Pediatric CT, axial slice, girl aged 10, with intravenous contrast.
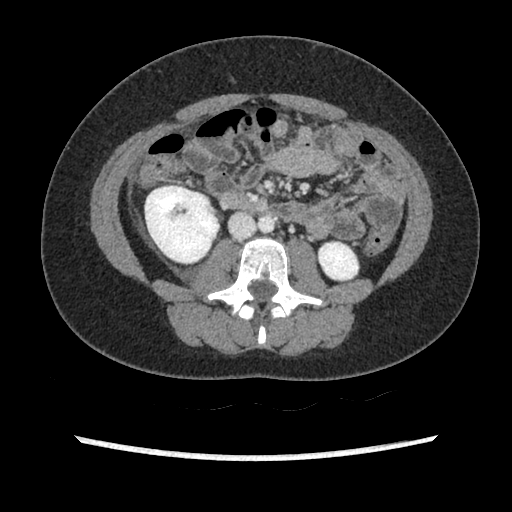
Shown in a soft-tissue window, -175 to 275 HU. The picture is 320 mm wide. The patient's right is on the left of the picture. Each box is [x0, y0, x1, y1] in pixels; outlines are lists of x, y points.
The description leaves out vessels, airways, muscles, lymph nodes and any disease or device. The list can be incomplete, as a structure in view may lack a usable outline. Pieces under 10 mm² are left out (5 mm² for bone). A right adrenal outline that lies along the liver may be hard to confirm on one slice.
Outlined structures:
Large intestine at outline 170,132 177,132 184,138 184,144 179,155 188,171 185,175 170,177 155,185 143,187 137,181 137,171 144,152 155,140; outline 261,106 269,106 279,111 285,112 289,116 289,118 287,120 278,119 271,125 261,128 253,127 243,122 242,120 246,114 255,108; outline 373,229 393,233 395,235 382,252 377,255 368,255 365,253 365,244 369,232. Right kidney at outline 166,185 181,186 206,195 219,222 219,229 209,251 196,262 180,264 172,261 156,246 148,231 144,215 146,197 152,190. Small intestine at outline 235,107 246,109 240,121 257,130 268,128 278,120 308,127 337,121 356,126 387,157 401,177 405,201 397,230 371,227 355,240 331,235 315,239 297,223 287,223 269,212 268,206 274,202 312,202 347,187 363,172 351,158 332,176 300,178 270,172 246,191 231,192 222,197 212,195 204,185 204,176 190,169 186,163 182,150 205,117. Duodenum: outline 235,194 246,195 248,200 256,208 257,212 250,213 242,209 230,207 225,199 228,196. The left kidney is at outline 329,241 340,241 353,250 359,261 359,271 356,275 345,281 337,281 331,279 326,275 318,261 318,249 322,244. Skeleton: outline 256,239 270,239 283,247 287,258 287,280 290,287 300,294 321,300 319,305 299,303 287,315 275,317 272,310 280,304 272,301 272,298 278,291 278,287 269,278 270,272 266,263 260,276 251,279 247,285 247,290 253,298 245,300 242,305 253,309 249,318 241,317 237,311 233,312 233,305 222,299 208,298 209,294 224,290 236,281 244,246; [258, 326, 265, 343]. Outer skin contour: outline 257,35 316,40 369,62 392,78 432,116 469,176 479,215 479,253 473,284 452,323 433,342 399,363 371,373 325,381 269,377 168,377 129,367 99,353 68,326 52,300 40,253 44,201 56,163 82,120 122,80 157,58 201,42.